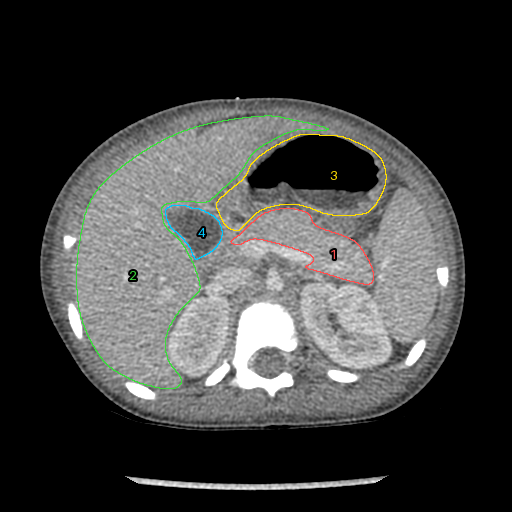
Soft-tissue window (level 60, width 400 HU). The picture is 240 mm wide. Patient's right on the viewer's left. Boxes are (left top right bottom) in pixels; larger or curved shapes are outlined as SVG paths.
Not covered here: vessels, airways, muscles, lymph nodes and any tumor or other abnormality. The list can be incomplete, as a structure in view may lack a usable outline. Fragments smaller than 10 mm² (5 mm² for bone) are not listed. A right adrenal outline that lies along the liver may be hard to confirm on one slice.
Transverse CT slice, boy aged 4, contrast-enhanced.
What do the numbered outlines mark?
1: pancreas
2: liver
3: stomach
4: gallbladder
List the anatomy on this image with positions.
[{"structure": "spinal canal", "location": ["(248 346 285 377)"]},
{"structure": "liver", "location": ["outline M264 115L308 122L328 129H297L285 133L257 149L239 174L209 201H177L161 208L164 224L181 241L193 262L200 288L175 316L165 338L167 358L179 374L181 383L175 388H159L129 379L109 367L99 356L86 333L78 308L77 253L90 199L122 165L169 136L211 122Z"]},
{"structure": "gallbladder", "location": ["(165 205 222 259)"]},
{"structure": "spleen", "location": ["outline M399 188L412 191L423 204L433 228L437 260L435 308L425 326L410 341L394 337L386 326L380 308L374 259L378 232Z"]},
{"structure": "stomach", "location": ["outline M299 134L343 136L374 151L381 158L386 174L384 188L376 204L368 212L355 215H332L298 204H280L260 210L239 230L228 228L216 208L218 199L243 178L259 155Z"]},
{"structure": "pancreas", "location": ["outline M279 208L305 211L317 226L354 240L369 260L373 271L372 282L358 283L308 269L305 266L313 260L309 254L278 243L255 238L241 244L231 243L230 241L258 216Z"]},
{"structure": "right kidney", "location": ["outline M205 296L227 298L229 303L227 335L223 350L212 368L201 375L192 377L181 372L175 365L170 355L169 341L187 307L197 298Z"]},
{"structure": "left kidney", "location": ["outline M314 285H351L369 293L375 300L389 340V357L368 367L348 366L331 357L312 337L302 314L303 291Z"]},
{"structure": "bones", "location": ["(64 235 76 248)", "(68 303 82 338)", "(126 382 155 399)", "(206 360 229 385)", "outline M259 302H269L282 307L292 320L293 335L296 339V346L290 351L267 345L257 349L251 355L252 358L248 360L247 367L261 377L271 379L283 372L291 375L293 383L290 386L279 388L273 395L262 387L247 389L233 383L236 368L232 361L239 320L245 309Z", "(328 369 357 382)", "(405 340 425 365)", "(438 267 448 286)"]},
{"structure": "skin surface", "location": ["outline M264 97L318 102L359 116L395 137L427 166L451 204L463 247L465 288L457 332L431 379L400 407L371 421L324 427L242 430L181 429L150 423L125 411L94 386L73 359L52 322L40 279L42 239L50 211L78 165L96 147L126 126L189 102Z"]}]